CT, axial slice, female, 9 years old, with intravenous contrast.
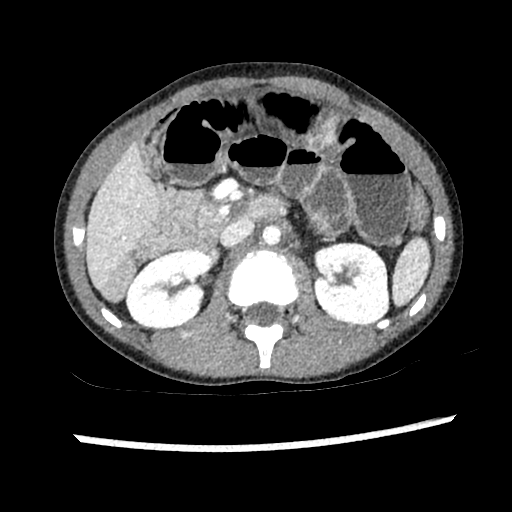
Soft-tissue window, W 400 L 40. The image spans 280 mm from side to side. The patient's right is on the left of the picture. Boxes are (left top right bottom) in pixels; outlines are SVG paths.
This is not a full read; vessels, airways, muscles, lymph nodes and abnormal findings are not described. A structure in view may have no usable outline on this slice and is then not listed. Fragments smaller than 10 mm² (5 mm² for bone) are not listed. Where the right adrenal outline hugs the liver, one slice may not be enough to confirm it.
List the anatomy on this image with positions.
Spinal canal: (245 302 280 328)
Liver: outline M135 141L144 173L157 197V215L108 279L96 289L87 267L88 218L105 177Z
Spleen: (392 236 430 307)
Pancreas: (196 201 221 227)
Duodenum: outline M263 192H272L279 194L286 200V202L279 207L277 216L268 220L252 217H243L237 219L226 225L220 231L218 239L213 246H207L203 242L200 235V231L203 228L215 223H225L235 219L245 210L258 194Z
Small intestine: outline M254 88L283 89L312 96L346 108L370 122L392 146L408 171L410 205L403 232L388 244L377 245L365 240L351 223L341 234L324 239L301 208L274 185H251L229 169L210 180L195 211V226L208 251L181 247L164 252L141 266L121 301L106 300L99 291L160 213L154 182L172 186L161 156L162 136L169 122L181 108L194 100Z
Large intestine: outline M176 105L179 107L163 127L158 139V159L160 175L157 179H151L146 173L144 167L139 145V136L144 128L155 117Z; (409 182 430 233)
Right kidney: outline M186 249L208 255L212 263L203 274L195 278L173 275L168 282L167 294L170 295L192 283L198 284L203 290L198 311L188 320L173 327H149L138 323L132 317L126 303V293L130 285L153 260L170 252Z
Left kidney: outline M344 242L358 243L370 248L380 257L386 269L388 310L369 323H351L336 319L321 307L316 297L315 281L318 276L334 286H354L358 282V269L353 264H339L326 274L316 265L315 255L318 250Z
Bones: (73 227 84 245); (102 308 121 327); outline M252 250H267L285 258L295 278L294 283L297 289L295 299L284 305L261 300L247 306L238 305L230 300L228 293L234 270Z; outline M275 323L281 326L282 336L273 345L269 367L262 368L260 367V356L257 345L253 340L245 336V329L249 324H253L260 327H269Z; (378 320 388 328); (409 294 425 315); (434 216 445 240)
Skin surface: outline M236 62L309 64L346 78L406 120L438 154L453 183L461 215L463 245L459 273L451 294L435 318L404 346L368 369L343 379L310 385L256 381L217 387L175 381L141 367L102 342L79 319L62 289L54 253L56 212L66 180L87 145L118 116L171 82L203 68Z